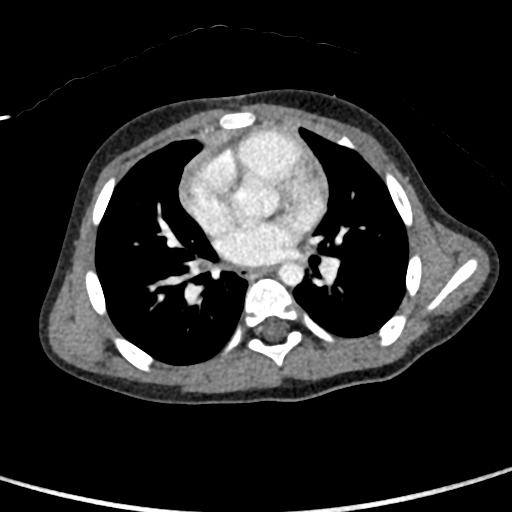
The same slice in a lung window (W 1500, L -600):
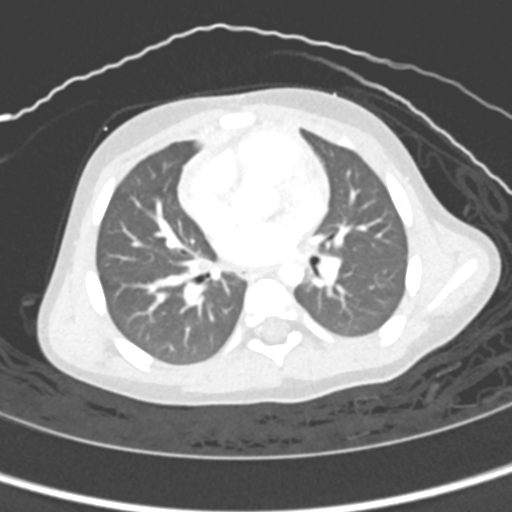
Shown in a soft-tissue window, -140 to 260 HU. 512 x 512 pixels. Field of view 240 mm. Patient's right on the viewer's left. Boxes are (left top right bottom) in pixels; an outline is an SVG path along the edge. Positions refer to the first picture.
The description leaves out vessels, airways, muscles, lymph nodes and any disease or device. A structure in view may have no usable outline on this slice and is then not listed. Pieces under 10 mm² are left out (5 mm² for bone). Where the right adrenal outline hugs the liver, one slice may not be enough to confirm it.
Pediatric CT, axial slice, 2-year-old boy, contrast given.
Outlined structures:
Spinal canal: (262 316 287 343)
Right lung: outline M182 140H196L201 147L183 167L177 196L182 208L203 232L215 257L209 259L195 253L186 262L185 272L170 275L151 285L150 289L183 283V297L191 306L199 305L203 299L205 285L197 280L202 274L208 273L215 281L223 272H231L244 280L247 286L235 327L220 349L203 361L178 365L152 356L127 339L115 326L108 313L96 269V241L112 194L125 175L148 155Z with a hole M159 217L168 224L185 249H171L165 244L164 238L158 234Z
Left lung: outline M302 130L352 150L359 156L383 183L405 231L407 264L403 294L390 316L369 333H335L313 318L294 296L296 287L307 283L325 289L328 296L333 295L334 286L344 301L346 292L336 283L342 259L322 251L320 247L324 243L326 249L331 246L339 248L352 229L351 225L340 223L335 234L328 239L326 234L318 232L328 212L330 183L324 164L302 136Z
Heart: outline M265 128L289 132L311 151L327 183V203L315 227L286 259L267 265H243L223 258L194 216L189 204L190 184L196 173L228 146L250 132Z
Thymus: outline M253 126L257 128L233 138L215 152L199 167L189 182L187 199L184 203L180 197L179 186L181 176L190 161L219 132Z
Esophagus: (238 266 270 277)
Bones: (86 272 104 313); outline M111 179H113L114 181L111 194L99 221L97 223H94L93 209L95 203L103 187Z; outline M117 339L125 340L147 354L151 358V361L147 366L148 368L146 370L140 369L126 359L116 345Z; (220 112 253 129); (228 330 240 349); (246 279 296 326); outline M292 332H298L300 334V339L284 355L281 364L279 365L271 357L259 351L253 350L249 346V343L254 339L259 340L265 346L282 345L287 342L288 336Z; outline M305 316L325 332L331 338V340L324 339L313 332L306 324L304 319Z; (339 137 352 147); (380 316 405 345); outline M388 175L392 176L395 179L404 191L408 199L412 213L411 223L409 224H407L404 221L394 203L387 185Z; (406 256 421 295); outline M469 260H474L476 262L475 269L468 277L450 291L436 306L429 309V305L445 287L454 274Z
Skin surface: outline M282 88L329 94L374 116L405 149L437 201L489 241L497 256V277L479 310L452 337L400 373L382 381L299 401L201 405L160 403L105 389L61 369L44 350L38 324L80 181L96 151L121 126L160 106L194 98Z